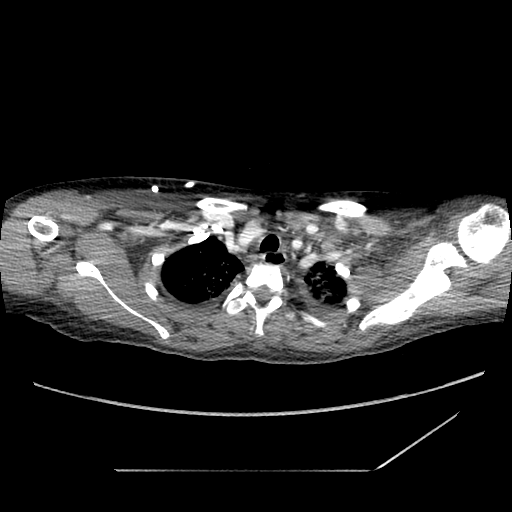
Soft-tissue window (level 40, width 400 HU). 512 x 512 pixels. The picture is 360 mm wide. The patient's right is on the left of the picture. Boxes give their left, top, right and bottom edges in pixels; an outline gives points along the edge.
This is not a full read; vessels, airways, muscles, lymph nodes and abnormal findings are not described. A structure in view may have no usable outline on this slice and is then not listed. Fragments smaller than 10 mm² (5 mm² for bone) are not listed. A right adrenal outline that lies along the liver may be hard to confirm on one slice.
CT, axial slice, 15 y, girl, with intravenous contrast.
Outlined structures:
[{"structure": "spinal canal", "location": ["left=255, top=288, right=270, bottom=302"]},
{"structure": "right lung", "location": ["outline (211, 236) (222, 242) (227, 250) (238, 259) (239, 271) (229, 285) (216, 296) (197, 303) (181, 301) (164, 286) (161, 279) (162, 266) (173, 253) (186, 246) (198, 244)"]},
{"structure": "left lung", "location": ["outline (318, 263) (323, 263) (327, 267) (330, 266) (335, 272) (335, 275) (344, 283) (345, 293) (338, 301) (328, 301) (326, 299) (330, 295) (330, 293) (327, 290) (320, 288) (313, 283) (314, 278) (311, 276) (311, 274) (313, 272) (312, 270) (314, 266)"]},
{"structure": "esophagus", "location": ["left=262, top=252, right=287, bottom=265"]},
{"structure": "skeleton", "location": ["left=27, top=215, right=58, bottom=241", "outline (79, 262) (89, 262) (97, 268) (107, 287) (129, 308) (141, 316) (136, 315) (126, 309) (110, 294) (106, 287) (97, 278) (87, 275) (80, 275) (76, 269) (76, 266)", "outline (144, 318) (151, 320) (165, 329) (168, 333) (167, 337) (163, 338) (158, 330)", "left=145, top=283, right=157, bottom=299", "left=152, top=253, right=163, bottom=265", "left=188, top=232, right=208, bottom=243", "left=197, top=198, right=245, bottom=215", "outline (238, 284) (241, 284) (242, 292) (237, 296) (233, 297) (233, 300) (242, 298) (245, 293) (249, 291) (254, 297) (254, 305) (258, 309) (265, 308) (272, 298) (275, 296) (277, 296) (282, 302) (273, 311) (268, 313) (263, 319) (261, 325) (261, 329) (263, 332) (262, 334) (256, 332) (256, 310) (248, 302) (246, 302) (246, 305) (236, 313) (229, 313) (227, 309) (228, 305) (224, 305) (228, 295)", "left=246, top=264, right=282, bottom=292", "left=307, top=317, right=323, bottom=325", "left=320, top=200, right=365, bottom=216", "left=335, top=262, right=349, bottom=277", "left=347, top=298, right=359, bottom=311", "outline (442, 242) (450, 243) (466, 264) (465, 267) (451, 265) (443, 270) (450, 281) (449, 288) (420, 304) (406, 319) (395, 323) (380, 321) (361, 329) (360, 324) (369, 313) (390, 302) (410, 287) (423, 269) (430, 249)", "left=458, top=205, right=508, bottom=263"]},
{"structure": "outer skin contour", "location": ["outline (110, 176) (181, 178) (285, 192) (494, 192) (502, 198) (510, 215) (510, 296) (497, 321) (428, 335) (389, 351) (311, 365) (249, 359) (206, 361) (127, 343) (83, 341) (10, 310) (1, 294) (0, 279) (1, 216) (9, 200) (25, 190) (45, 184)"]}]